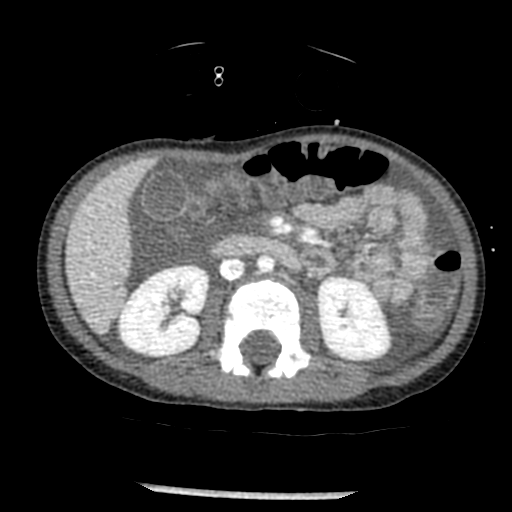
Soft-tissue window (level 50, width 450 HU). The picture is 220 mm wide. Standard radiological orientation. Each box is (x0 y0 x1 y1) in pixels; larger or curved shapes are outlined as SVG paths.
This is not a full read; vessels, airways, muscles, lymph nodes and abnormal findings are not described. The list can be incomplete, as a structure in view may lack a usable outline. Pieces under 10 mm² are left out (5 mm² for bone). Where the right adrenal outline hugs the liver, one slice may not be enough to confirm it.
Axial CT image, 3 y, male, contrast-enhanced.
Anatomy:
Liver: outline M148 157L157 159L133 189L127 205L131 257L124 300L108 331L99 335L82 317L68 285L66 244L70 225L80 203L100 180L120 166Z
Gallbladder: (141 170 188 220)
Duodenum: outline M231 235L258 236L280 241L289 246L296 253L299 259L300 267L298 269H292L272 254L266 252L226 257L214 255L212 251L214 246L220 240Z
Small intestine: outline M377 184L413 191L427 212L425 233L432 245L429 262L403 304L382 305L370 286L345 268L348 259L369 256L385 242L397 257L400 254L398 243L404 236L401 224L388 233L377 234L368 225L366 211L355 223L333 229L304 221L290 211L291 207L303 203L335 204L344 196L358 195Z; (301 247 337 276)
Large intestine: (166 224 184 239); outline M287 139L351 144L377 150L389 157V169L383 178L365 187L272 208L264 206L258 188L253 184L251 202L246 209L239 207L236 195L228 190V206L215 199L204 215H189L190 201L203 193L209 180L219 178L273 143Z; outline M447 246L461 250L459 289L442 322L435 329L425 331L415 325L412 320V309L417 294L418 282L429 268L432 257Z
Right kidney: outline M180 265L197 266L207 273L209 279L203 306L192 316L199 322L196 342L181 352L167 356H149L131 350L123 343L118 332V320L125 301L155 273Z
Left kidney: outline M328 276L356 280L370 289L385 318L390 335L389 349L383 356L373 360H355L338 356L328 348L322 336L317 307L319 285Z
Bones: outline M263 280L283 285L297 302L298 341L301 349L310 357L308 364L299 368L291 377L283 373L279 377H273L268 373L275 366L282 347L268 329H253L238 344L242 363L249 370L247 375H236L231 370L224 371L219 359L225 336V322L232 317L228 307L232 296L244 284Z
Skin surface: outline M328 124L376 136L421 157L453 187L474 222L484 261L483 306L467 350L443 379L402 401L373 410L219 409L161 403L138 397L96 377L61 346L47 324L40 303L37 250L42 226L54 198L82 166L110 149L137 140L247 139Z